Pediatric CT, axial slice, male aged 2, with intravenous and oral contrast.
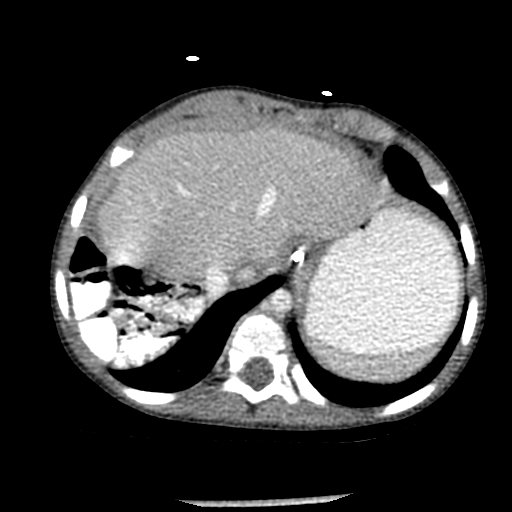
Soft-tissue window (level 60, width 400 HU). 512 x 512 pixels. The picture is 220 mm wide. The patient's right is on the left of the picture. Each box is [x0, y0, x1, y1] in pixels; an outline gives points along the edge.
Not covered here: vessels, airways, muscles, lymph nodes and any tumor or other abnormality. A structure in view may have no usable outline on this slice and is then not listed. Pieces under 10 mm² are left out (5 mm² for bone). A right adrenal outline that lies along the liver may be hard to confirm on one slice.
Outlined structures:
| Label | Position |
|---|---|
| Spinal canal | [242, 357, 274, 391] |
| Right lung | [117, 268, 139, 293]; outline 272,277 279,284 235,320 217,358 209,370 194,383 174,391 155,391 129,385 117,376 119,372 137,370 165,356 225,296 239,290 248,290; [147, 285, 163, 291] |
| Left lung | outline 458,327 460,332 457,340 446,361 433,377 425,384 401,397 376,405 347,405 330,399 314,386 306,375 300,360 300,353 303,349 321,369 341,380 377,386 397,385 408,381 427,368 440,354; outline 392,147 400,148 417,163 425,182 442,200 449,212 453,227 428,206 405,195 397,189 389,174 387,152 |
| Esophagus | [290, 243, 309, 269] |
| Liver | outline 265,124 305,132 342,150 376,184 379,190 376,206 361,220 333,237 296,238 237,270 212,263 204,277 199,279 121,261 106,252 96,229 96,212 114,183 145,146 177,130 239,131 |
| Spleen | outline 311,346 358,357 372,358 416,354 435,346 439,346 439,349 423,366 401,379 390,382 372,382 350,379 326,369 310,352 309,348 |
| Stomach | outline 393,204 410,205 427,213 448,231 455,242 463,269 464,287 461,309 450,331 441,341 419,351 385,356 353,354 307,341 302,332 301,317 306,285 319,249 371,213 |
| Large intestine | outline 79,230 93,235 104,253 116,261 145,266 186,280 206,281 208,298 203,311 169,348 155,358 132,367 112,368 97,359 81,341 70,310 65,271 70,246 |
| Bones | [55, 271, 68, 318]; [71, 195, 86, 228]; [110, 146, 133, 166]; [124, 389, 173, 404]; outline 260,314 270,318 278,325 282,333 283,349 288,362 285,373 297,397 294,403 289,403 279,394 252,402 240,393 223,388 225,382 233,374 230,371 228,352 232,347 235,333 246,318 with a hole 256,355 266,357 274,370 272,382 259,391 254,391 235,375 245,361; outline 297,364 301,368 304,376 309,383 324,399 324,403 322,405 317,404 301,395 298,385 292,374 292,369; outline 429,385 432,385 434,388 421,401 395,413 383,413 390,404; [433, 181, 447, 194]; [461, 224, 474, 264]; [462, 298, 477, 344] |
| Skin surface | outline 218,85 248,86 297,98 346,102 370,108 414,136 441,162 455,182 481,248 486,279 485,311 476,342 464,365 444,391 421,410 393,421 324,432 256,431 180,422 143,412 119,399 83,373 66,352 52,314 50,273 56,235 68,203 107,146 134,120 170,98 |